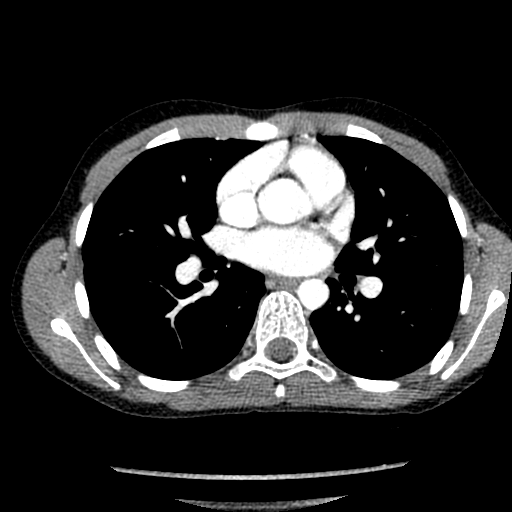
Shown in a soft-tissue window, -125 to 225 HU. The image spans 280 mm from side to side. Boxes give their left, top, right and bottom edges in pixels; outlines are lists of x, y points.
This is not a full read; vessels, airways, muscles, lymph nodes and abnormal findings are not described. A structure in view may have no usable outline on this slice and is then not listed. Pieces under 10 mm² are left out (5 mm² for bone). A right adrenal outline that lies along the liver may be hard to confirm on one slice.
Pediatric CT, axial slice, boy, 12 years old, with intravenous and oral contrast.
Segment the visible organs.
- Vertebral canal: outline (277, 338) (284, 338) (290, 341) (292, 345) (292, 352) (285, 359) (276, 359) (270, 354) (269, 345) (273, 340)
- Right lung: outline (197, 138) (222, 142) (247, 140) (258, 145) (235, 161) (219, 178) (214, 196) (215, 220) (198, 236) (209, 251) (224, 260) (226, 268) (240, 264) (258, 272) (263, 277) (264, 291) (240, 348) (226, 363) (194, 377) (164, 379) (131, 365) (104, 335) (90, 307) (82, 252) (96, 204) (134, 159) (158, 146) with a hole (181, 213) (187, 215) (196, 238) (194, 242) (171, 237) (162, 225) (167, 223) (176, 231) (177, 217) with a hole (192, 250) (199, 253) (208, 268) (200, 278) (204, 281) (210, 279) (212, 269) (216, 268) (220, 284) (211, 296) (184, 307) (172, 327) (164, 316) (176, 304) (175, 298) (186, 297) (201, 287) (198, 282) (181, 286) (173, 276) (175, 266)
- Left lung: outline (329, 136) (379, 144) (416, 167) (447, 201) (459, 234) (461, 291) (451, 328) (431, 358) (394, 377) (364, 377) (337, 365) (323, 349) (310, 320) (313, 313) (332, 304) (330, 280) (340, 285) (339, 292) (346, 300) (335, 310) (351, 314) (355, 322) (359, 322) (362, 315) (355, 310) (349, 294) (373, 300) (384, 289) (384, 282) (378, 275) (355, 273) (349, 292) (340, 281) (342, 272) (337, 270) (336, 261) (352, 241) (356, 191) (344, 165) (321, 141) with a hole (388, 216) (394, 220) (389, 230) (385, 228) with a hole (377, 231) (381, 235) (376, 247) (382, 257) (374, 266) (371, 251) (360, 252) (353, 243) with a hole (406, 231) (417, 237) (408, 237) (399, 243) (397, 239)
- Heart: outline (286, 141) (306, 142) (331, 155) (343, 169) (353, 193) (354, 216) (345, 244) (326, 269) (309, 275) (271, 273) (245, 264) (231, 247) (218, 213) (217, 191) (227, 172) (256, 150)
- Esophagus: left=278, top=278, right=298, bottom=287
- Bone: outline (58, 317) (67, 323) (72, 333) (94, 365) (105, 376) (118, 384) (118, 388) (115, 388) (109, 384) (89, 364) (83, 356) (80, 349) (70, 339) (65, 336) (57, 334) (52, 329) (50, 323) (52, 320); outline (89, 204) (91, 204) (91, 213) (83, 239) (81, 243) (78, 245) (75, 241) (77, 223) (82, 212); outline (78, 282) (83, 286) (87, 297) (87, 317) (84, 317) (80, 313) (77, 306) (75, 298) (75, 286); outline (96, 336) (100, 336) (113, 350) (119, 366) (117, 369) (107, 362) (98, 349) (95, 342); outline (140, 376) (146, 376) (159, 380) (185, 381) (187, 383) (184, 388) (177, 391) (159, 391) (151, 389) (144, 385) (139, 379); left=146, top=128, right=179, bottom=147; outline (283, 291) (295, 298) (305, 312) (307, 352) (313, 358) (322, 363) (329, 363) (335, 369) (335, 375) (329, 381) (308, 369) (282, 378) (256, 369) (248, 371) (239, 379) (230, 376) (230, 370) (239, 363) (249, 360) (257, 352) (256, 329) (263, 301) (270, 294) with a hole (279, 335) (294, 341) (298, 350) (296, 357) (286, 364) (270, 361) (263, 354) (263, 348) (267, 342); outline (262, 122) (266, 122) (275, 126) (277, 129) (276, 135) (267, 139) (249, 138) (246, 135) (246, 130) (252, 124); left=276, top=386, right=283, bottom=396; left=346, top=124, right=381, bottom=142; outline (355, 377) (367, 380) (391, 381) (397, 383) (398, 385) (395, 389) (386, 392) (370, 391) (359, 387) (354, 379); outline (448, 342) (452, 343) (452, 350) (449, 356) (440, 369) (435, 373) (431, 373) (430, 369) (432, 361) (438, 352); outline (494, 289) (499, 290) (503, 294) (504, 301) (486, 318) (473, 345) (458, 366) (445, 379) (442, 378) (442, 374) (460, 358) (469, 345) (484, 315) (489, 295); outline (450, 196) (457, 202) (464, 216) (466, 224) (466, 234) (464, 236) (460, 232) (450, 206); left=460, top=275, right=471, bottom=313
- Body surface (skin): outline (340, 96) (387, 104) (430, 127) (448, 145) (481, 194) (510, 225) (510, 301) (491, 355) (472, 385) (439, 409) (410, 415) (262, 412) (155, 419) (125, 414) (98, 403) (53, 376) (32, 356) (20, 338) (12, 316) (14, 274) (24, 250) (53, 209) (82, 154) (102, 131) (131, 112) (168, 100) (199, 99) (242, 107) (270, 108)